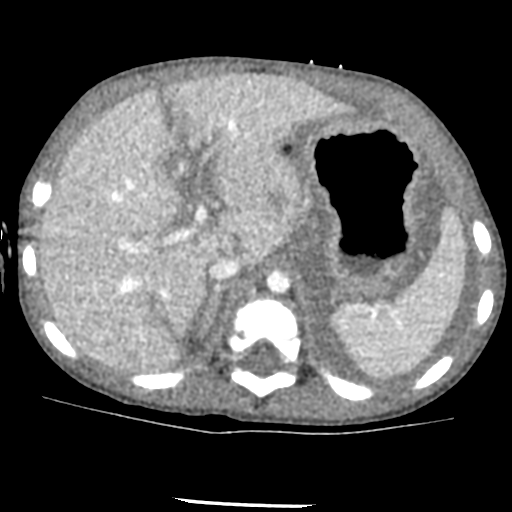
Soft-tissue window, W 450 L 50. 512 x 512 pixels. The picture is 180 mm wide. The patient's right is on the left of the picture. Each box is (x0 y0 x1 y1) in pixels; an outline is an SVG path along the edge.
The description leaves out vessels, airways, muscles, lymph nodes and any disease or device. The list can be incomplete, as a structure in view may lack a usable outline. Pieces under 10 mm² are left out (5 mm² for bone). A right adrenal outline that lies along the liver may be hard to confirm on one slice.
Transverse CT slice, female under 2 years old, IV contrast given.
On this slice:
Vertebral canal: (250 347 275 373)
Liver: outline M230 72L293 76L357 111L344 117L302 125L295 133L283 134L276 140L275 152L293 165L300 185L302 211L293 233L273 253L256 263L244 265L224 258L208 266L207 292L189 322L183 351L172 366L147 373L116 371L81 350L68 338L48 302L40 268L39 242L54 180L78 138L124 100L156 86Z; area 70.5 cm²
Spleen: outline M447 205L460 219L465 250L463 285L453 318L436 346L411 370L394 378L370 375L354 362L336 337L330 324L332 313L346 302L383 303L396 299L421 275L430 261L441 236L442 211Z; area 13.0 cm²
Stomach: (276 136 299 159); outline M356 117H379L399 124L413 138L421 158V175L413 200L415 244L389 290L376 298H344L332 289L325 259L324 215L305 158L306 139L314 129Z; area 20.8 cm²
Right adrenal: (197 283 220 341)
Bone: (22 245 36 275); (32 181 51 206); (44 321 76 357); (132 372 183 389); outline M258 299L278 301L293 314L297 328L296 337L300 341L294 361H285V356L265 337L257 339L241 351H234L230 345L229 340L232 336L236 335L240 339L244 338V333L235 329L234 321L237 311L249 302Z; outline M237 368L242 371H248L260 378H266L277 372H286L293 375L295 377V380L291 385L285 387H278L265 395L258 396L232 379L231 374Z; (324 372 372 400); (415 356 452 388); (473 221 491 254); (477 289 493 324)
Body surface (skin): outline M208 55L315 63L385 78L420 99L462 149L510 258V269H507L510 291L476 360L454 385L428 404L386 421L335 427L268 425L162 413L120 403L83 385L57 365L34 336L17 296L13 260L20 195L43 145L78 99L106 78L155 62Z